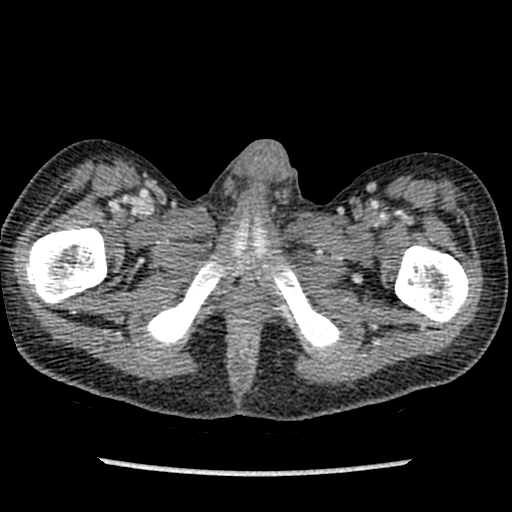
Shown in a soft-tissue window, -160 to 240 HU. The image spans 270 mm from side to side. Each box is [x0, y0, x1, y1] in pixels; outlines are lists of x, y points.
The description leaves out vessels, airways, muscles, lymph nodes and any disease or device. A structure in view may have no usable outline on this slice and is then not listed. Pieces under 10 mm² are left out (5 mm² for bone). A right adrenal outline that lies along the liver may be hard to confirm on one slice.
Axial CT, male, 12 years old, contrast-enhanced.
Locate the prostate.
Outline 242,282 249,282 256,287 257,292 255,299 249,303 242,303 236,295 237,287.
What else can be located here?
Rectum: outline 242,310 250,311 254,316 255,322 249,336 246,339 237,339 234,336 234,319 236,315
Right proximal femur: outline 86,229 96,230 102,238 107,266 105,277 97,284 57,303 45,303 37,294 28,273 27,258 30,251 39,239 49,234
Left proximal femur: outline 414,246 448,254 464,272 467,282 466,297 456,313 447,321 435,321 429,318 400,299 394,290 404,255
Other bones: outline 210,263 213,264 209,267 210,269 220,275 183,335 175,341 168,343 155,338 148,329 150,322 161,312 180,304 184,300 187,291 200,270; outline 287,271 292,272 295,276 309,306 316,313 329,320 337,329 339,333 337,336 338,338 335,341 320,347 314,345 301,332 301,329 275,280 275,278 283,278 287,280 288,277 283,274 283,272
Skin surface: outline 90,139 115,142 134,151 182,192 192,196 207,189 241,151 260,140 273,141 283,148 302,190 317,201 331,198 364,171 393,158 421,152 454,158 467,166 489,192 510,257 510,298 499,327 477,362 448,383 391,401 306,421 175,417 93,395 56,381 35,369 23,357 14,339 1,300 1,221 29,180 51,157 71,144